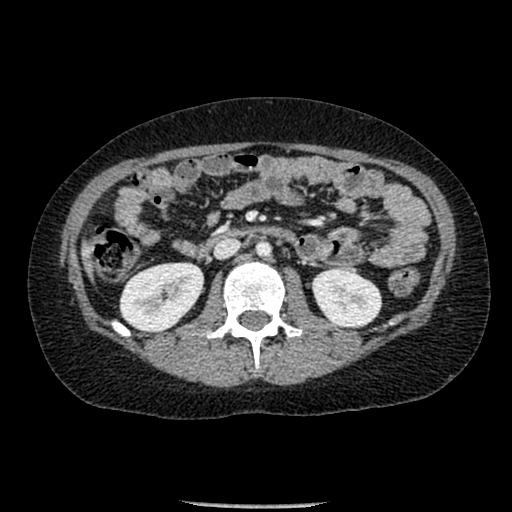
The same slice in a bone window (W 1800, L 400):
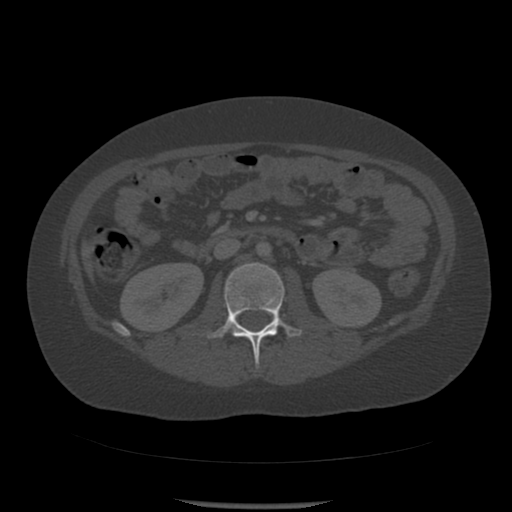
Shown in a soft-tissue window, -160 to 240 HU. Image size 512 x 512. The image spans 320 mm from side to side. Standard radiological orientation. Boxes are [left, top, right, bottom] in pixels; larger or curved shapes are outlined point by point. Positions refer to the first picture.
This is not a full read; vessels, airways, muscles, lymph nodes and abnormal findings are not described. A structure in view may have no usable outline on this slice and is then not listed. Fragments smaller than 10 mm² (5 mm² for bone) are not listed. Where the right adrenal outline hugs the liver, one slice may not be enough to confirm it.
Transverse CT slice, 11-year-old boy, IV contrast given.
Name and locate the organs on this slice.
The liver is at outline 83,239 85,240 88,250 92,282 88,276 82,260 81,248. The large intestine is at [89, 226, 139, 283]; [132, 168, 150, 185]; [388, 266, 420, 296]. Small intestine: outline 215,153 324,157 352,162 375,170 387,179 399,180 422,198 429,209 431,221 424,227 427,234 425,255 416,262 388,267 374,262 353,265 318,260 303,262 294,249 294,241 299,234 321,235 336,227 347,226 356,229 362,240 370,242 388,231 392,223 382,201 374,196 359,196 356,199 358,209 345,213 335,208 339,195 330,185 301,181 297,189 302,201 297,204 289,205 270,198 235,209 222,208 219,202 229,191 257,179 254,171 201,174 190,191 171,194 163,215 145,201 142,218 163,234 150,245 146,246 115,221 114,203 123,187 144,188 158,167 170,170 183,160; [171, 236, 195, 255]; [205, 211, 219, 227]. Right kidney at outline 182,262 199,267 203,274 201,291 191,307 174,324 162,331 142,331 128,323 120,313 119,302 129,279 152,266. Duodenum: outline 257,226 271,226 289,230 294,234 293,241 289,242 281,237 266,233 249,233 238,236 229,236 221,239 214,244 210,248 209,253 204,258 197,258 197,250 199,246 206,240 225,232. Spinal canal: [241, 311, 267, 329]. Left kidney: outline 329,270 348,270 374,284 380,294 381,304 379,312 369,323 350,327 335,323 325,315 314,296 312,282 318,274. Skeleton: [112, 322, 129, 335]; outline 252,262 264,264 277,273 283,285 283,298 278,316 283,323 295,328 299,327 301,330 299,335 291,337 286,329 279,325 274,335 264,336 259,345 257,366 252,343 246,337 235,336 230,331 220,337 208,337 226,322 228,311 225,305 224,288 229,275 236,268 with a hole 246,309 264,310 273,318 260,330 252,331 236,321 236,316. Outer skin contour: outline 251,96 320,100 388,122 438,157 469,194 481,222 487,250 489,314 475,353 463,369 438,391 398,405 325,415 247,413 215,419 165,419 86,403 49,366 32,322 27,279 34,232 53,193 90,155 129,128 183,108.